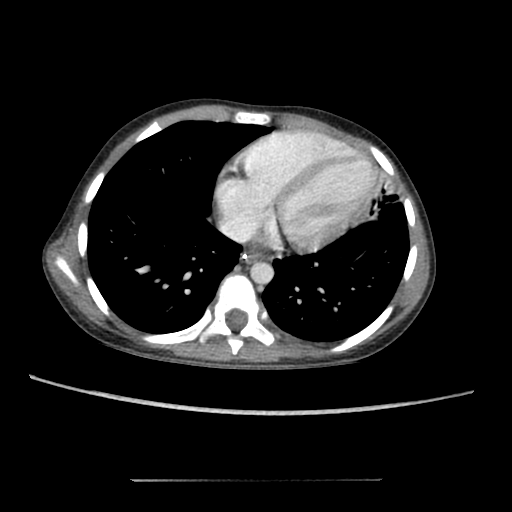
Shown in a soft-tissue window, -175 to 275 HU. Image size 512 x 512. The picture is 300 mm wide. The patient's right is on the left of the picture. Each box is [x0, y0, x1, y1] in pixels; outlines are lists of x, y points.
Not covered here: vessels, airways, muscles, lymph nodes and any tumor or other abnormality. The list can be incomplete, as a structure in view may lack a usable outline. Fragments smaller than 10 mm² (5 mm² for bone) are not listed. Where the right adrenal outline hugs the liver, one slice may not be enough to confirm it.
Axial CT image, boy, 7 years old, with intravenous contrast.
Structures:
Right lung: outline 188,120 254,124 261,126 263,133 224,162 215,178 211,207 205,218 217,231 240,246 237,262 223,276 212,299 194,323 177,331 152,333 127,323 113,311 100,292 88,263 88,217 104,178 132,147 173,124 with a hole 146,264 151,266 146,274 140,275 135,271 136,267 with a hole 186,271 191,271 192,276 183,281 181,278
Heart: outline 292,129 317,131 339,138 364,152 376,164 379,184 367,215 335,239 304,253 275,251 230,238 219,230 213,210 214,192 221,171 235,154 249,144 269,134
Spinal canal: [224, 310, 246, 331]
Esophagus: [239, 250, 258, 266]
Left lung: outline 387,197 394,198 393,201 403,208 409,249 401,278 383,310 362,329 333,341 303,339 279,327 262,300 262,293 274,277 273,262 289,256 314,254 350,230 374,221 381,209 380,204 387,203
Bones: [56, 258, 75, 281]; [78, 224, 86, 255]; [85, 173, 103, 202]; outline 88,279 90,279 93,282 104,300 107,306 106,314 98,307 92,297 88,288; [136, 122, 160, 140]; outline 207,310 209,310 211,318 193,339 167,344 154,343 145,339 149,336 170,334 185,330 197,323 204,316; outline 236,275 251,284 258,306 257,320 273,336 273,341 268,345 251,335 243,336 240,334 248,322 248,314 237,307 229,309 224,314 225,324 230,331 228,335 212,333 205,335 202,341 200,340 204,332 215,319 215,307 220,297 221,287 227,278; [228, 338, 242, 354]; [236, 112, 268, 123]; outline 389,307 391,308 391,311 388,316 382,324 366,338 348,348 338,351 333,350 336,347 343,344 350,337 369,326; [371, 147, 393, 174]; [404, 199, 414, 225]; [404, 246, 416, 279]
Skin surface: outline 198,98 324,110 367,129 393,152 423,205 433,239 435,274 429,295 416,317 386,347 359,361 323,367 203,367 151,359 109,347 86,333 68,315 46,278 42,257 46,242 77,185 103,146 128,122 159,106